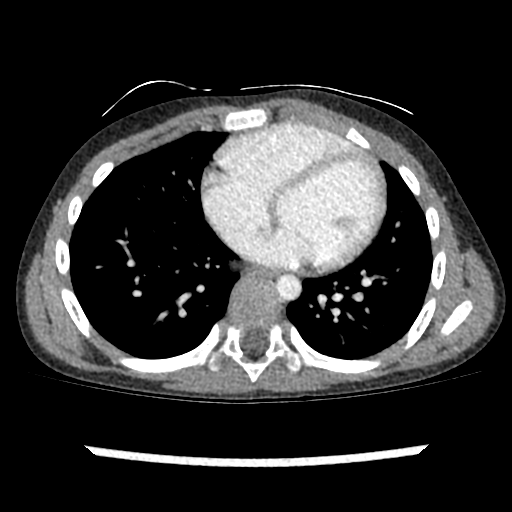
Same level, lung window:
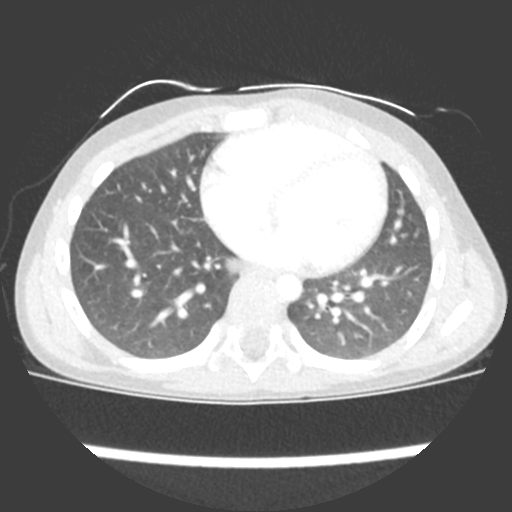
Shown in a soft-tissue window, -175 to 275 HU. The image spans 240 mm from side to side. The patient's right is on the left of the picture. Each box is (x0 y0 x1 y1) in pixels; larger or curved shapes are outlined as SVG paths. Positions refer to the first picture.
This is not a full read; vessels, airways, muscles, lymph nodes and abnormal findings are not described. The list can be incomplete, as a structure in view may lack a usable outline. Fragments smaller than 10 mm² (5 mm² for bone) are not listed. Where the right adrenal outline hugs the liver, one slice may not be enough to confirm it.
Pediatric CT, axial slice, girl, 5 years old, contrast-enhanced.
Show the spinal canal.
At (240 327 269 355).
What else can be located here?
- Right lung: outline M196 132H214L221 138L199 176L200 219L233 254L225 259V268L235 278L223 314L194 347L165 357H141L113 343L88 318L72 282L70 242L82 209L115 169Z with a hole M124 224L130 233V250L138 262L137 268L125 266V254L111 240L123 236Z with a hole M207 255L213 260L209 270L202 266Z with a hole M138 272L146 275L140 279L144 294L141 298H133L129 292L133 277Z with a hole M199 281L206 290L187 302L188 316L184 320L172 313L165 325L149 326L175 297Z; 52.6 cm²
- Left lung: outline M323 278L330 279V291L325 293L315 287L313 289L314 300L312 301L308 298L305 304L313 312V317L316 320L321 318L323 314H329L331 317L330 321L333 324H339L343 315L365 330L369 334V342L365 349L360 350L359 354H354L346 346V339L341 331L335 334L337 336V347L333 351L324 353L319 351L302 336L296 324L288 316V307L299 300L305 292V282Z; (338 272 358 290); outline M386 166L397 173L423 215L431 268L415 318L398 337L377 349L372 348L374 333L344 304L348 301L360 304L366 316L379 321L380 318L365 303L366 291L376 282L384 288L399 276L402 268L397 265L390 275L375 270L370 273L364 267L355 271L350 269L377 240L388 214Z; 22.6 cm²
- Heart: outline M283 121L305 122L347 138L378 160L384 177L386 205L374 237L354 260L325 275L289 273L246 259L218 236L204 215L202 176L218 148L240 130Z; 49.4 cm²
- Esophagus: (242 262 279 279)
- Bones: (56 240 69 272); outline M64 290H68L73 294L85 315L89 327L87 334H84L77 327L68 313L62 299V292Z; (68 197 81 222); (92 162 112 184); outline M214 327H217L219 330L218 338L215 345L202 363L164 372L138 371L128 367L123 363V360L127 358L161 360L179 356L193 350L201 344Z; (222 328 241 361); (225 110 265 129); outline M276 326L281 331L283 342L293 353L297 351L290 337V331L293 328L308 346L320 354L341 360H367L375 362L376 365L366 371L345 373L309 365L302 361L296 369H293L291 367L294 361L293 359L284 353L268 361L259 375L253 380L241 363L259 364L265 363L268 360L266 352L270 345V332Z; (347 129 367 147); (400 167 419 193); outline M430 300H433L435 302V308L431 319L417 340L413 344L408 345V333L418 315Z; (426 208 439 236); (432 252 445 287); outline M465 301H468L471 304V308L468 314L452 331L449 333H444L442 331L444 324L454 310Z
- Skin surface: outline M296 85L326 90L383 110L414 131L437 156L479 228L505 288V309L487 343L457 367L421 381L358 395L269 403L185 401L130 394L68 377L43 363L29 347L20 328L16 306L17 275L36 217L73 155L112 122L155 104L189 96L239 95Z